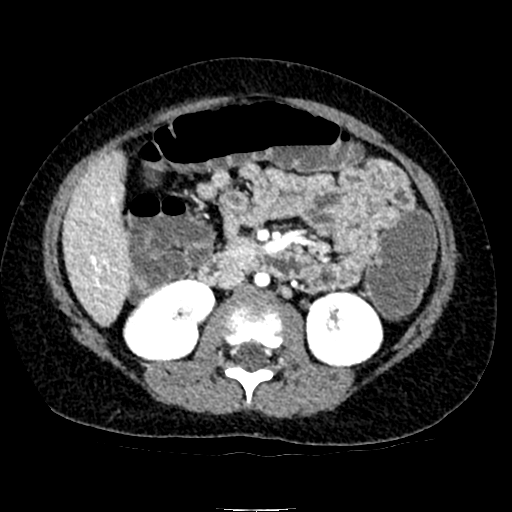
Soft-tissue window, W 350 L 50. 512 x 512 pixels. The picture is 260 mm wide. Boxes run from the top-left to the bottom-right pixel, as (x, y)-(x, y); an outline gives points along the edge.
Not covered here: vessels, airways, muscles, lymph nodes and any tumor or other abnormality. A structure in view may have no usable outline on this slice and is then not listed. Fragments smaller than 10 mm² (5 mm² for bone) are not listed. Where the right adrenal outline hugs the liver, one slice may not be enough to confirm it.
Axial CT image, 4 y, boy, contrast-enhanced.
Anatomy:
Liver: outline (117, 149) (125, 159) (121, 211) (128, 247) (128, 280) (122, 306) (105, 327) (88, 313) (72, 286) (66, 268) (62, 232) (68, 205) (78, 182) (99, 158); area 22.4 cm². Large bowel at outline (140, 193) (180, 199) (193, 215) (211, 226) (214, 235) (212, 252) (197, 267) (133, 302) (127, 295) (131, 254) (124, 207); outline (258, 99) (291, 104) (338, 124) (364, 147) (363, 157) (342, 169) (311, 172) (286, 168) (264, 159) (197, 172) (165, 171) (141, 164) (140, 146) (152, 136) (155, 128) (173, 116); outline (410, 208) (422, 209) (430, 215) (436, 234) (436, 253) (427, 286) (417, 306) (405, 317) (389, 321) (376, 309) (364, 278) (380, 236) (398, 220) (404, 210); area 63.6 cm². The right kidney is at outline (179, 280) (203, 283) (213, 294) (212, 307) (198, 325) (194, 346) (187, 354) (174, 359) (148, 359) (137, 355) (124, 338) (126, 320) (146, 298); area 13.3 cm². The gallbladder is at (144, 169)-(161, 186). Duodenum: outline (217, 254) (231, 255) (233, 256) (234, 260) (223, 270) (215, 284) (207, 284) (199, 280) (196, 277) (196, 274) (201, 266) (209, 258); (245, 251)-(310, 280); area 5.4 cm². Small bowel: outline (368, 157) (382, 158) (401, 168) (416, 197) (416, 204) (405, 207) (395, 221) (379, 231) (375, 250) (359, 281) (340, 289) (314, 290) (307, 283) (306, 277) (313, 262) (336, 262) (344, 255) (335, 252) (331, 239) (319, 235) (303, 219) (290, 217) (266, 221) (257, 227) (241, 226) (237, 234) (227, 240) (217, 199) (202, 199) (196, 191) (198, 182) (208, 181) (215, 172) (223, 170) (229, 174) (235, 189) (250, 196) (252, 183) (237, 172) (246, 164) (254, 163) (261, 170) (273, 166) (298, 175) (327, 172) (335, 179) (342, 170) (360, 167); area 36.7 cm². The pancreas is at outline (237, 237) (250, 238) (262, 249) (248, 256) (242, 263) (238, 263) (236, 261) (236, 257) (232, 253) (226, 252) (224, 250) (226, 245) (232, 239); area 1.6 cm². Vertebral canal at (236, 343)-(265, 370). Left kidney at outline (335, 292) (345, 292) (361, 298) (374, 310) (381, 325) (382, 337) (377, 349) (366, 359) (350, 365) (333, 365) (320, 360) (308, 343) (307, 319) (310, 308) (318, 299); area 11.5 cm². Bone: outline (229, 368) (241, 368) (248, 372) (268, 370) (271, 373) (271, 376) (268, 379) (258, 383) (253, 389) (251, 396) (248, 398) (246, 391) (241, 383) (235, 378) (227, 375) (226, 371); (228, 310)-(281, 347). Body surface (skin) at outline (223, 57) (286, 60) (319, 68) (365, 86) (418, 121) (441, 145) (463, 176) (483, 220) (491, 248) (496, 286) (495, 336) (485, 367) (468, 396) (431, 427) (393, 441) (340, 447) (297, 445) (251, 437) (134, 437) (67, 419) (50, 406) (37, 387) (22, 358) (1, 300) (1, 243) (26, 188) (59, 141) (108, 98) (173, 68).